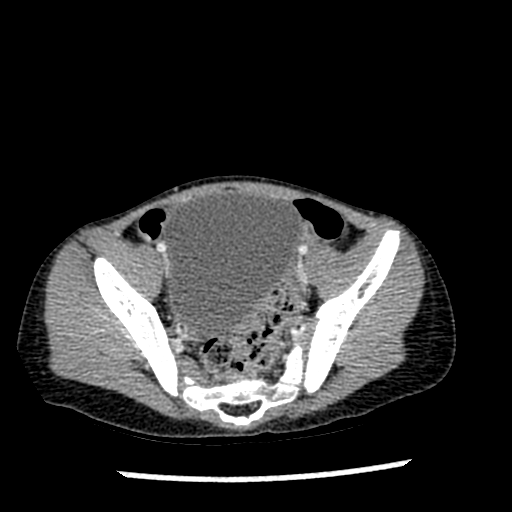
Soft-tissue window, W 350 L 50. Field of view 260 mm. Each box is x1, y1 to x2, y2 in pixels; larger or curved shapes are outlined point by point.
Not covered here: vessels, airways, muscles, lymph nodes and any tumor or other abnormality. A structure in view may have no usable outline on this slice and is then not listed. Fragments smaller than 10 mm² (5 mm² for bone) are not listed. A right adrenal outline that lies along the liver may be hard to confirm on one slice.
Pediatric CT, axial slice, girl, 7 years old, with intravenous and oral contrast.
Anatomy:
Small intestine: outline [173, 202, 177, 203, 177, 207, 168, 220, 161, 239, 157, 242, 143, 241, 139, 237, 136, 228, 136, 221, 140, 214, 150, 207]. The large intestine is at outline [290, 269, 293, 273, 297, 294, 297, 311, 284, 325, 274, 350, 255, 325, 252, 314]; outline [306, 196, 313, 197, 325, 204, 335, 207, 344, 215, 347, 223, 346, 228, 338, 239, 334, 241, 324, 241, 320, 239, 314, 233, 311, 226, 301, 219, 290, 201, 296, 197]. Urinary bladder: outline [220, 193, 258, 194, 285, 201, 297, 217, 300, 235, 285, 271, 243, 319, 228, 328, 203, 330, 183, 324, 174, 313, 165, 233, 170, 220, 186, 203, 200, 196]. Rectum at outline [241, 327, 253, 327, 265, 339, 272, 354, 272, 370, 268, 374, 255, 377, 230, 381, 220, 380, 202, 365, 198, 351, 199, 343, 207, 335, 223, 333]. The skeleton is at outline [100, 257, 110, 263, 155, 309, 175, 362, 177, 395, 171, 394, 162, 386, 147, 358, 135, 345, 132, 337, 127, 337, 129, 332, 101, 296, 94, 273, 94, 263]; outline [297, 345, 301, 348, 302, 373, 300, 381, 294, 384, 297, 388, 294, 397, 290, 401, 267, 408, 259, 418, 247, 424, 237, 425, 224, 421, 213, 408, 200, 410, 190, 405, 183, 396, 184, 390, 191, 385, 186, 383, 186, 377, 193, 381, 192, 386, 201, 388, 225, 386, 243, 380, 258, 380, 267, 386, 282, 384, 280, 379, 287, 368, 287, 357] with a hole [256, 399, 261, 399, 263, 403, 248, 418, 228, 416, 216, 406, 220, 401, 242, 403]; outline [388, 230, 396, 230, 399, 233, 399, 243, 388, 272, 351, 321, 323, 381, 317, 389, 309, 392, 304, 381, 308, 354, 319, 321, 316, 314, 323, 304, 343, 293, 356, 281]. The outer skin contour is at outline [226, 175, 282, 180, 328, 200, 386, 214, 412, 230, 431, 254, 447, 289, 453, 312, 455, 351, 444, 377, 426, 391, 359, 417, 306, 431, 238, 438, 149, 436, 96, 421, 47, 400, 32, 379, 18, 345, 25, 301, 45, 258, 68, 235, 85, 224, 140, 206, 179, 184].